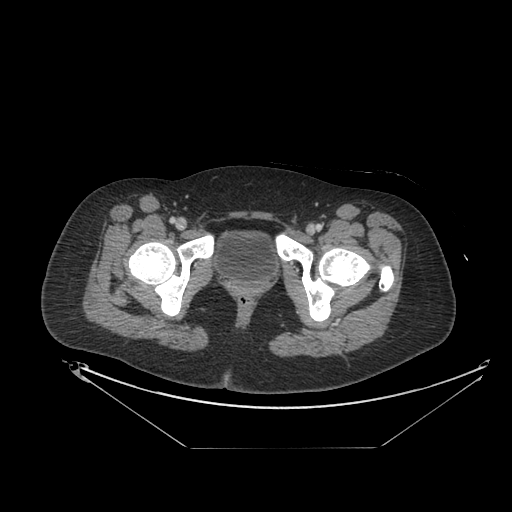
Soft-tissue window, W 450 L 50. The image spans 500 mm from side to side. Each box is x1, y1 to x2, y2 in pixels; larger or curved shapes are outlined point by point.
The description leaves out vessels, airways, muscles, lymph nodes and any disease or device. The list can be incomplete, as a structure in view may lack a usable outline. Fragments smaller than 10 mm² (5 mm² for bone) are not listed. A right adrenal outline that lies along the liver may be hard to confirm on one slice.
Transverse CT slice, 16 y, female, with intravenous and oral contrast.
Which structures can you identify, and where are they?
Right proximal femur at x1=129 y1=242 x2=174 y2=284. Urinary bladder: outline [224, 231, 261, 231, 267, 233, 271, 238, 277, 259, 277, 270, 274, 277, 267, 281, 259, 281, 246, 277, 227, 278, 221, 275, 214, 267, 213, 258, 218, 237]. Uterus and cervix: x1=228 y1=280 x2=267 y2=294. Rectum at x1=238 y1=295 x2=254 y2=322. Left proximal femur: x1=319 y1=248 x2=369 y2=285; x1=379 y1=267 x2=393 y2=291. Other bones at outline [206, 235, 210, 235, 213, 239, 213, 251, 208, 258, 197, 257, 190, 263, 189, 279, 182, 294, 180, 310, 175, 315, 168, 315, 162, 310, 162, 299, 154, 287, 166, 281, 173, 274, 178, 277, 180, 275, 182, 263, 177, 249, 189, 241]; outline [282, 234, 300, 243, 312, 254, 309, 271, 311, 280, 315, 281, 318, 278, 321, 278, 322, 281, 334, 291, 329, 302, 330, 313, 324, 320, 316, 321, 309, 314, 307, 295, 301, 280, 303, 274, 303, 266, 301, 262, 297, 259, 284, 260, 278, 254, 276, 238]. Outer skin contour: outline [222, 166, 288, 168, 338, 186, 393, 194, 414, 206, 433, 230, 451, 277, 455, 318, 446, 338, 401, 365, 353, 385, 330, 391, 274, 395, 181, 385, 117, 359, 77, 351, 57, 341, 44, 323, 40, 296, 54, 246, 76, 207, 94, 190, 117, 180, 178, 180].